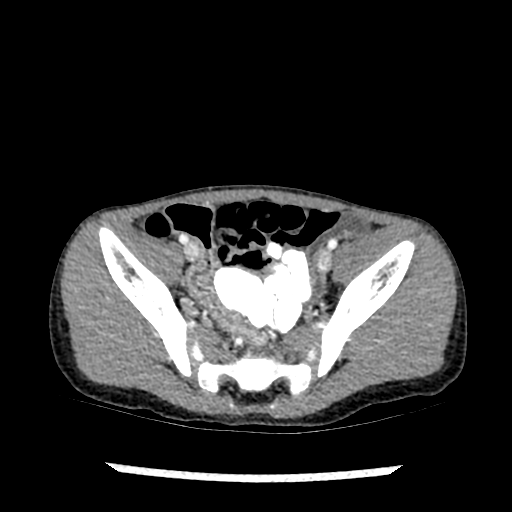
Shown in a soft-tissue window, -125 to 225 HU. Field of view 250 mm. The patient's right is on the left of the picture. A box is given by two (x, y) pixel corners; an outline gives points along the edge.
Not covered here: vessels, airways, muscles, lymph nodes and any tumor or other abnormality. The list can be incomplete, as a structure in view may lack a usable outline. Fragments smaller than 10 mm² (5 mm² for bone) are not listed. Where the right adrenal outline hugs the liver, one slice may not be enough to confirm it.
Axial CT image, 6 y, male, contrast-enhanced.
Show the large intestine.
Outline (180, 201) (209, 205) (214, 211) (212, 238) (215, 264) (211, 284) (218, 299) (249, 323) (241, 335) (230, 333) (223, 328) (192, 297) (188, 289) (186, 272) (199, 257) (198, 244) (190, 236) (176, 233) (172, 226) (170, 235) (163, 239) (153, 238) (142, 230) (141, 222) (145, 216) (152, 212) (165, 215) (163, 209) (167, 205); about 10.6 cm² on this slice.
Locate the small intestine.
Outline (240, 200) (269, 200) (307, 208) (350, 210) (365, 217) (370, 225) (369, 231) (363, 235) (332, 239) (319, 250) (317, 266) (325, 281) (324, 292) (301, 309) (294, 325) (284, 333) (267, 325) (254, 326) (226, 305) (214, 287) (216, 210) (220, 204); about 32.0 cm² on this slice.
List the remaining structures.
- Rectum: (245, 328)-(268, 347)
- Skeleton: outline (104, 227) (110, 230) (170, 293) (177, 310) (187, 324) (185, 345) (191, 372) (188, 376) (179, 370) (170, 357) (157, 330) (112, 278) (99, 239) (99, 231); (192, 345)-(202, 360); outline (243, 358) (265, 358) (281, 365) (296, 366) (305, 364) (310, 368) (310, 378) (307, 386) (298, 393) (292, 392) (290, 388) (291, 381) (286, 375) (277, 377) (262, 389) (243, 388) (235, 378) (226, 373) (218, 375) (216, 380) (217, 389) (214, 392) (200, 385) (198, 369) (204, 362) (223, 366) (232, 365); outline (406, 240) (411, 242) (414, 248) (408, 267) (394, 292) (350, 333) (329, 369) (319, 376) (322, 332) (344, 290) (364, 270)
- Outer skin contour: outline (234, 185) (314, 192) (414, 216) (431, 225) (457, 264) (465, 294) (466, 351) (454, 380) (433, 395) (373, 406) (341, 421) (315, 427) (227, 426) (177, 421) (108, 405) (74, 388) (54, 357) (49, 333) (49, 301) (60, 255) (77, 226) (104, 208) (172, 198) (199, 188)